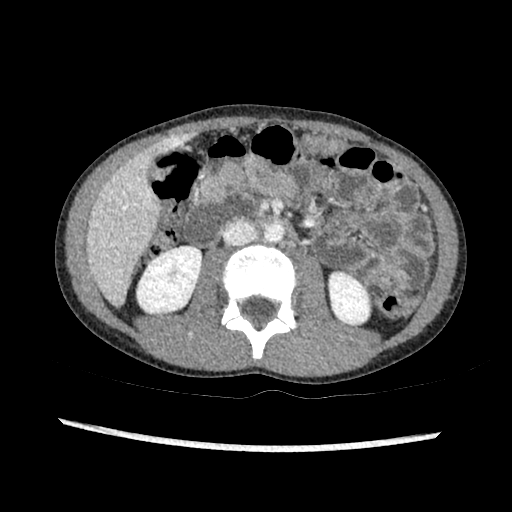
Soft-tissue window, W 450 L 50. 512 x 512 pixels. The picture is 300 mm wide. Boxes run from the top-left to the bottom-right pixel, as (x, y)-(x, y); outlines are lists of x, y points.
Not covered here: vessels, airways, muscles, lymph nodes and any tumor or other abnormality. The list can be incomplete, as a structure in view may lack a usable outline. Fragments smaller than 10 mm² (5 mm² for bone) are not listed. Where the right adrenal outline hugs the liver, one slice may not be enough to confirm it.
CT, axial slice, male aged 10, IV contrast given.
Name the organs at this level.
Liver, right kidney, large intestine, duodenum, small intestine and left kidney.
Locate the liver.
Outline (192, 132) (196, 133) (155, 156) (146, 170) (148, 187) (159, 204) (158, 220) (135, 260) (123, 302) (116, 306) (101, 291) (88, 262) (86, 232) (94, 203) (113, 175) (131, 158) (160, 140).
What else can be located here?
Right kidney: outline (181, 246) (193, 246) (202, 255) (199, 271) (187, 302) (179, 309) (170, 312) (154, 313) (144, 310) (137, 300) (137, 287) (143, 272) (157, 257)
Large intestine: outline (178, 150) (195, 156) (200, 169) (190, 202) (185, 210) (179, 239) (175, 245) (142, 265) (138, 260) (139, 256) (156, 233) (162, 208) (150, 187) (149, 179) (156, 161) (164, 154); (301, 134)-(348, 155); (373, 288)-(421, 317)
Duodenum: outline (233, 191) (247, 193) (258, 201) (259, 213) (257, 221) (254, 223) (242, 218) (231, 218) (226, 223) (218, 240) (212, 246) (199, 247) (191, 244) (183, 233) (185, 219) (191, 207) (201, 201) (217, 200)
Small intestine: outline (269, 124) (289, 128) (300, 146) (313, 157) (337, 155) (352, 147) (368, 146) (381, 159) (393, 162) (405, 173) (418, 190) (418, 209) (428, 218) (433, 239) (427, 276) (420, 287) (403, 292) (391, 291) (348, 271) (330, 267) (318, 258) (310, 244) (312, 236) (335, 213) (351, 209) (334, 195) (313, 191) (301, 199) (297, 208) (278, 196) (260, 193) (247, 184) (231, 185) (219, 197) (203, 199) (200, 196) (199, 185) (206, 175) (205, 153) (210, 143) (221, 135) (233, 135) (245, 142)
Left kidney: (328, 271)-(371, 325)
Skeleton: outline (254, 245) (279, 250) (291, 262) (295, 278) (290, 296) (295, 327) (271, 336) (259, 358) (253, 357) (250, 341) (242, 331) (231, 330) (222, 323) (230, 299) (223, 281) (225, 267) (234, 253) with a hole (258, 293) (281, 302) (277, 317) (261, 331) (256, 331) (240, 315) (236, 305) (237, 300)
Outer skin contour: outline (230, 104) (301, 108) (349, 118) (403, 146) (436, 175) (461, 219) (466, 266) (461, 293) (452, 314) (424, 346) (377, 371) (337, 383) (294, 383) (257, 374) (189, 377) (159, 369) (120, 351) (98, 337) (76, 316) (60, 288) (54, 248) (62, 208) (78, 178) (100, 155) (132, 134) (185, 114)